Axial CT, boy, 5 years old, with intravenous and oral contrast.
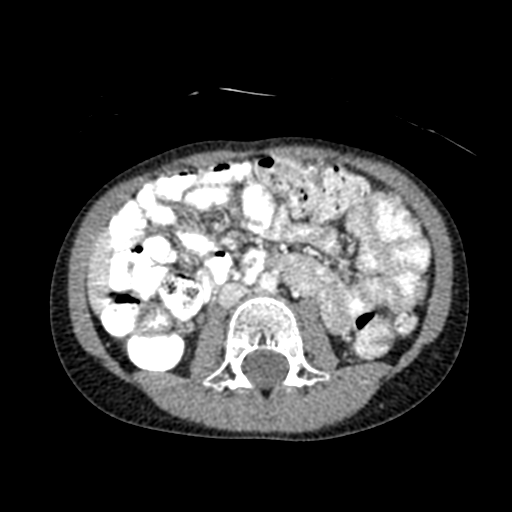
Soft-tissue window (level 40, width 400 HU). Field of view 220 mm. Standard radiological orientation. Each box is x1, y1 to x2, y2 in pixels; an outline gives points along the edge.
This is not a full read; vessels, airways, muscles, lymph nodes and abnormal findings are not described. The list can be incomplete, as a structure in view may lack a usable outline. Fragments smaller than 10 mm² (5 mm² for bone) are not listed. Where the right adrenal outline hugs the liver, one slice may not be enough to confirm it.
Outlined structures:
| Organ or tissue | Where |
|---|---|
| Liver | outline [103, 230, 107, 231, 109, 237, 109, 262, 107, 284, 100, 308, 99, 310, 97, 310, 91, 305, 87, 284, 92, 250, 99, 235] |
| Small intestine | outline [243, 158, 249, 159, 255, 180, 286, 208, 288, 216, 297, 224, 326, 228, 339, 222, 377, 191, 400, 196, 425, 232, 431, 251, 428, 285, 422, 303, 415, 308, 394, 311, 370, 305, 360, 307, 352, 312, 347, 333, 334, 335, 328, 330, 318, 303, 313, 298, 302, 296, 271, 270, 263, 271, 251, 285, 246, 285, 242, 282, 240, 269, 234, 268, 225, 278, 216, 302, 213, 305, 206, 303, 200, 277, 203, 258, 196, 251, 187, 249, 175, 254, 148, 299, 134, 291, 110, 286, 113, 255, 110, 222, 117, 210, 132, 199, 148, 180] |
| Large intestine | outline [181, 253, 191, 253, 200, 259, 197, 278, 203, 292, 203, 305, 194, 319, 195, 330, 189, 334, 183, 356, 173, 369, 141, 369, 127, 356, 124, 346, 101, 324, 106, 294, 109, 291, 128, 292, 148, 302]; outline [271, 152, 301, 161, 334, 163, 362, 172, 373, 179, 369, 194, 339, 219, 326, 224, 298, 221, 288, 207, 256, 176, 254, 159, 260, 154]; outline [369, 309, 387, 315, 408, 311, 414, 313, 418, 318, 417, 325, 412, 332, 404, 336, 388, 354, 374, 361, 359, 359, 352, 350, 354, 318, 359, 312] |
| Bones | outline [257, 297, 283, 302, 295, 320, 305, 361, 313, 369, 325, 373, 328, 376, 326, 379, 309, 385, 286, 385, 284, 381, 289, 371, 288, 359, 281, 352, 263, 346, 248, 352, 240, 364, 241, 372, 250, 387, 232, 389, 226, 384, 217, 389, 204, 383, 225, 361, 230, 322, 234, 313, 243, 303] |
| Skin surface | outline [284, 136, 326, 139, 381, 154, 415, 174, 443, 203, 463, 245, 469, 286, 467, 324, 451, 368, 429, 395, 401, 415, 369, 429, 321, 440, 198, 437, 141, 427, 105, 413, 71, 381, 57, 354, 50, 325, 50, 287, 54, 266, 75, 217, 109, 180, 167, 150, 200, 141] |